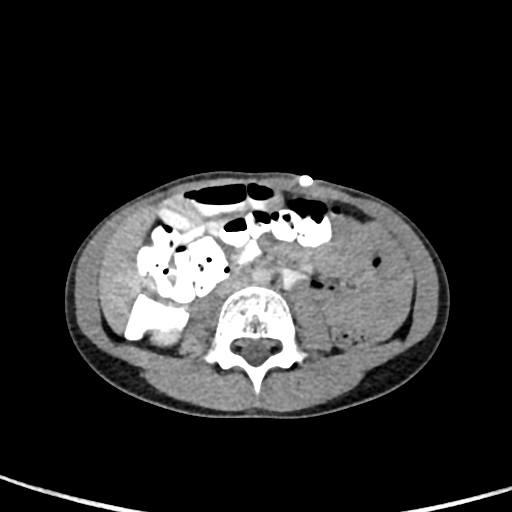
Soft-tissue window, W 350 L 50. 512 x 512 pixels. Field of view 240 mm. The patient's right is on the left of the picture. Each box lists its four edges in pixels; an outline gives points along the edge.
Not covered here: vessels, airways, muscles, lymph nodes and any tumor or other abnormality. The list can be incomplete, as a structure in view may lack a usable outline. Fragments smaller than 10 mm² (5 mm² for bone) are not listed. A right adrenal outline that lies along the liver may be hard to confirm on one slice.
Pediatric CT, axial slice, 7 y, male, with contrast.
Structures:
- Liver: outline (149, 205) (154, 207) (154, 212) (134, 259) (139, 290) (122, 330) (116, 332) (103, 312) (99, 297) (99, 277) (104, 255) (118, 227) (131, 214)
- Small intestine: left=139, top=277, right=154, bottom=293; outline (228, 182) (268, 184) (287, 197) (320, 199) (326, 203) (327, 210) (301, 215) (287, 206) (275, 209) (253, 207) (226, 219) (219, 226) (216, 237) (205, 233) (186, 242) (182, 240) (180, 232) (167, 222) (160, 222) (152, 228) (156, 208) (166, 198) (189, 188); outline (344, 215) (363, 222) (374, 220) (385, 227) (411, 266) (413, 287) (409, 311) (399, 327) (380, 341) (366, 328) (329, 325) (311, 299) (284, 291) (281, 276) (272, 267) (276, 262) (274, 256) (262, 253) (236, 270) (226, 256) (227, 249) (241, 248) (265, 235) (281, 242) (316, 248) (332, 238) (331, 220)
- Large intestine: outline (162, 223) (175, 229) (184, 244) (204, 235) (213, 238) (231, 271) (210, 291) (190, 302) (182, 330) (157, 329) (140, 339) (130, 340) (124, 336) (124, 331) (137, 297) (153, 294) (156, 290) (152, 280) (138, 274) (136, 258) (141, 247) (150, 240) (151, 232); outline (336, 205) (340, 207) (342, 213) (329, 220) (331, 236) (327, 241) (315, 247) (305, 246) (294, 241) (283, 241) (271, 234) (251, 238) (241, 246) (228, 244) (220, 237) (220, 229) (226, 221) (241, 216) (252, 209) (272, 211) (288, 208) (304, 217) (325, 214); left=330, top=328, right=376, bottom=349
- Right kidney: left=150, top=329, right=179, bottom=346
- Bones: outline (251, 286) (271, 290) (285, 302) (294, 329) (295, 349) (303, 355) (288, 367) (276, 365) (268, 368) (257, 392) (248, 373) (241, 366) (223, 368) (216, 360) (206, 359) (216, 346) (216, 331) (225, 302) (234, 293) with a hole (260, 335) (279, 339) (283, 349) (258, 367) (249, 365) (229, 350) (229, 344) (234, 338) (256, 338)
- Skin surface: outline (268, 173) (292, 174) (302, 185) (318, 177) (365, 192) (399, 210) (420, 229) (439, 257) (449, 291) (445, 329) (425, 365) (406, 382) (379, 397) (339, 411) (300, 418) (222, 418) (185, 414) (138, 399) (98, 375) (74, 344) (66, 321) (64, 300) (70, 265) (88, 234) (118, 207) (168, 182) (204, 174)